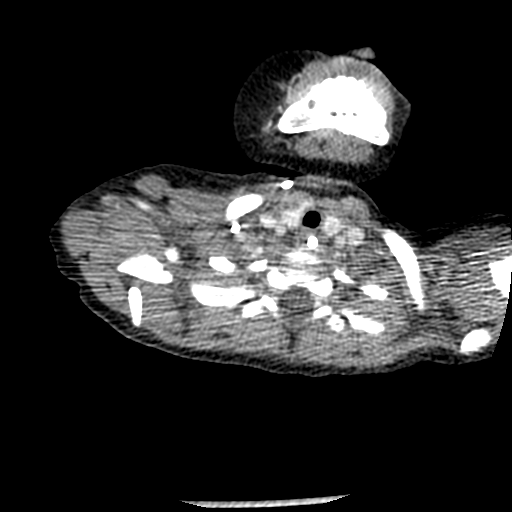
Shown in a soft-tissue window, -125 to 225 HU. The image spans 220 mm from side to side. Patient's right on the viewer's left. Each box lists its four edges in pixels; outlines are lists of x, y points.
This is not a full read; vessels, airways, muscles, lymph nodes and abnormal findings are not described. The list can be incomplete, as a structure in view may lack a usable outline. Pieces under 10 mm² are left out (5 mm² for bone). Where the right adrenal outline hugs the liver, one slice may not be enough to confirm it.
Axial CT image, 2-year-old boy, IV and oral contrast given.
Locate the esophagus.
At left=300, top=232, right=327, bottom=252.
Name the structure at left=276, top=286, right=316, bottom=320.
Spinal canal.
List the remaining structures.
Bones: left=118, top=254, right=171, bottom=283; left=128, top=287, right=142, bottom=325; left=165, top=249, right=177, bottom=261; left=192, top=284, right=254, bottom=307; left=209, top=256, right=234, bottom=273; outline (249, 194) (256, 194) (260, 196) (262, 199) (261, 203) (255, 208) (237, 217) (235, 219) (237, 223) (233, 224) (232, 221) (226, 217) (227, 208) (229, 204) (236, 198); left=242, top=295, right=277, bottom=317; left=249, top=259, right=267, bottom=271; outline (272, 267) (277, 268) (277, 270) (284, 275) (287, 271) (284, 268) (292, 270) (304, 270) (307, 274) (316, 276) (313, 280) (315, 282) (328, 278) (331, 282) (332, 290) (326, 296) (319, 296) (307, 287) (298, 285) (298, 282) (289, 285) (285, 289) (275, 288) (269, 284) (267, 279) (267, 275) (270, 271) (270, 268); outline (339, 75) (362, 79) (368, 87) (373, 87) (373, 95) (386, 115) (384, 127) (388, 139) (384, 144) (345, 134) (335, 128) (288, 133) (278, 127) (284, 112) (303, 97) (311, 86); left=287, top=248, right=319, bottom=263; left=313, top=305, right=331, bottom=318; left=328, top=314, right=343, bottom=331; left=333, top=269, right=352, bottom=282; left=342, top=309, right=383, bottom=334; left=361, top=284, right=387, bottom=300; outline (388, 230) (395, 233) (403, 239) (412, 249) (416, 257) (416, 261) (418, 263) (417, 264) (419, 268) (419, 283) (421, 293) (423, 296) (421, 298) (423, 301) (423, 306) (421, 308) (419, 308) (419, 305) (415, 302) (415, 299) (412, 296) (410, 288) (407, 284) (404, 271) (386, 242) (384, 235); left=461, top=329, right=489, bottom=351; left=489, top=256, right=511, bottom=296
Skin surface: outline (292, 49) (365, 54) (405, 98) (409, 110) (405, 131) (393, 160) (372, 189) (376, 202) (389, 215) (415, 227) (483, 213) (510, 220) (510, 306) (495, 343) (481, 359) (464, 364) (422, 364) (386, 373) (343, 376) (281, 374) (189, 359) (143, 345) (119, 333) (86, 305) (61, 270) (52, 248) (53, 227) (72, 202) (95, 186) (115, 176) (160, 164) (215, 171) (239, 168) (243, 156) (233, 128) (233, 109) (238, 91) (262, 60)